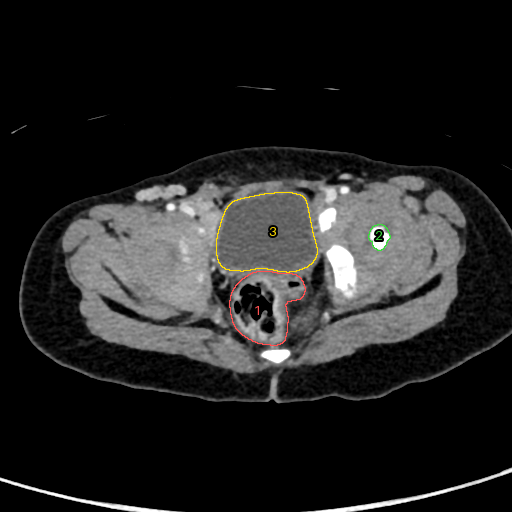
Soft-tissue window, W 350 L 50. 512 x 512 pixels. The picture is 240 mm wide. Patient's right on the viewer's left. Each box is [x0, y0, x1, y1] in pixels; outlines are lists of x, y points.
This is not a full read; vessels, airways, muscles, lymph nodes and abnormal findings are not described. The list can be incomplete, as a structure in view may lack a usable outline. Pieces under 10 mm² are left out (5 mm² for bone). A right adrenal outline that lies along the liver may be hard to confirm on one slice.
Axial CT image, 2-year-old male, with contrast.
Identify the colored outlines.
1: rectum
2: left femoral head
3: urinary bladder
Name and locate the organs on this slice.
- Urinary bladder: outline 274,192 292,192 305,198 317,247 315,259 307,267 289,272 266,268 225,269 216,255 216,238 225,209 234,200
- Rectum: outline 256,271 296,274 305,287 300,299 288,301 285,305 288,316 287,332 285,340 277,345 257,343 248,339 232,322 229,307 231,292 242,278
- Left femoral head: [368, 224, 390, 250]
- Other bones: [262, 350, 289, 362]; [319, 208, 335, 231]; outline 334,245 344,248 353,259 352,266 355,270 355,281 353,285 349,283 347,284 347,290 351,292 350,295 347,295 336,286 334,269 327,255 327,252
- Outer skin contour: outline 250,146 297,146 351,152 402,165 439,166 468,178 510,218 510,339 446,373 379,397 291,403 208,401 110,383 57,363 30,340 20,317 20,280 30,245 52,214 82,198 169,172 211,154